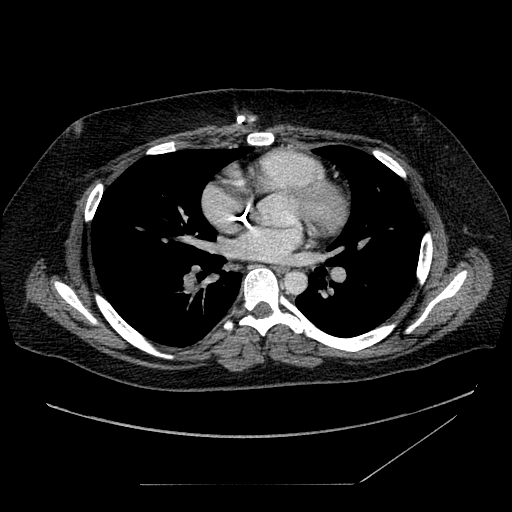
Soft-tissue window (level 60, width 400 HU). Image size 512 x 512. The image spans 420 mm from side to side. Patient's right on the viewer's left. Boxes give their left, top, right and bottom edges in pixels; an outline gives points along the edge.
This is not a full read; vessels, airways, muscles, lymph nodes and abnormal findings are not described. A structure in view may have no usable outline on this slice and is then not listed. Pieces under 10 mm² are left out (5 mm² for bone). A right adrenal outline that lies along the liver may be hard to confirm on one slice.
CT, axial slice, 16 y, boy, with intravenous and oral contrast.
Outlined structures:
- Spinal canal: left=254, top=302, right=269, bottom=317
- Right lung: outline (242, 147) (249, 148) (249, 151) (217, 171) (201, 192) (201, 212) (214, 229) (215, 238) (212, 241) (202, 239) (197, 232) (160, 238) (165, 244) (174, 240) (222, 256) (225, 262) (221, 269) (241, 275) (237, 294) (222, 317) (194, 343) (178, 346) (150, 339) (113, 307) (98, 280) (92, 258) (91, 234) (92, 220) (102, 196) (121, 174) (145, 156) (180, 150) with a hole (179, 205) (189, 217) (186, 223) (177, 210) with a hole (195, 263) (202, 269) (197, 274) (199, 279) (210, 271) (217, 272) (220, 278) (206, 288) (203, 299) (200, 291) (189, 305) (189, 296) (181, 291) (183, 275)
- Left lung: outline (324, 146) (348, 146) (359, 150) (396, 174) (411, 196) (421, 227) (415, 279) (407, 296) (383, 321) (348, 337) (324, 331) (296, 305) (296, 299) (308, 287) (308, 278) (320, 266) (326, 272) (325, 286) (317, 293) (324, 299) (334, 294) (332, 283) (341, 284) (347, 276) (341, 265) (327, 265) (326, 262) (346, 248) (343, 244) (336, 247) (331, 247) (331, 244) (350, 217) (352, 191) (344, 172) (316, 152) with a hole (369, 235) (371, 239) (357, 252) (357, 242)
- Heart: outline (275, 146) (295, 147) (323, 158) (341, 171) (349, 186) (351, 208) (347, 220) (328, 250) (311, 263) (286, 265) (233, 259) (223, 252) (202, 214) (204, 190) (222, 169) (248, 154)
- Esophagus: left=278, top=266, right=289, bottom=274
- Skeleton: outline (57, 282) (64, 284) (74, 293) (80, 303) (95, 319) (94, 322) (89, 320) (61, 296) (55, 285); outline (98, 185) (100, 185) (102, 188) (101, 195) (92, 217) (87, 219) (85, 216) (86, 203) (90, 193); outline (97, 297) (100, 297) (106, 301) (115, 312) (129, 326) (135, 330) (155, 351) (168, 357) (162, 355) (155, 355) (145, 351) (125, 339) (116, 331) (102, 313) (96, 300); left=148, top=142, right=174, bottom=153; left=225, top=322, right=231, bottom=327; outline (256, 268) (269, 270) (275, 277) (278, 295) (283, 297) (320, 332) (337, 338) (353, 338) (386, 326) (391, 326) (391, 330) (380, 340) (356, 351) (331, 347) (309, 336) (305, 331) (298, 333) (283, 323) (272, 325) (262, 334) (254, 327) (240, 323) (247, 316) (260, 319) (268, 318) (274, 313) (274, 310) (265, 301) (259, 301) (251, 309) (246, 307) (244, 281) (248, 274) with a hole (279, 302) (295, 314) (293, 316) (283, 314) (278, 309); left=248, top=132, right=273, bottom=145; outline (376, 151) (381, 152) (394, 160) (403, 170) (404, 174) (401, 175) (397, 173) (382, 162) (374, 154); outline (463, 271) (466, 273) (465, 277) (457, 291) (450, 297) (446, 297) (438, 301) (427, 313) (423, 320) (410, 331) (408, 331) (408, 329) (422, 316) (428, 305) (444, 290) (458, 274); outline (426, 235) (428, 235) (431, 240) (431, 262) (424, 281) (421, 281) (417, 274) (417, 268) (420, 254) (424, 258) (426, 256) (427, 244) (425, 242) (423, 244) (422, 242) (423, 238)
- Outer skin contour: outline (223, 88) (323, 88) (371, 92) (413, 102) (440, 120) (490, 182) (510, 221) (510, 290) (492, 346) (420, 369) (364, 381) (287, 384) (233, 391) (146, 389) (22, 347) (12, 332) (1, 290) (1, 221) (10, 199) (39, 158) (68, 126) (94, 112)